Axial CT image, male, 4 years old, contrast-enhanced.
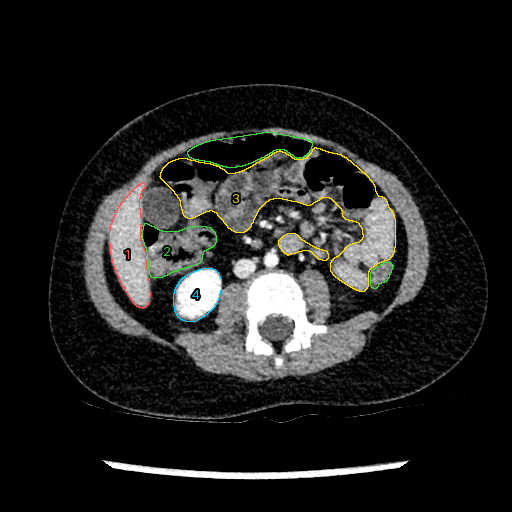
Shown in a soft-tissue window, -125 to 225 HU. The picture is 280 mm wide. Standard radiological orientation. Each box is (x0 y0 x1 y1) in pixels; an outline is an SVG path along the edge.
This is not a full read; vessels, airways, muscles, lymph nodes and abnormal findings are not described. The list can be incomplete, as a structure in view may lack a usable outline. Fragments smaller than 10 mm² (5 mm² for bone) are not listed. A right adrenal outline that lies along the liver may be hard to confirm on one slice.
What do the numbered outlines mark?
1: liver
2: large bowel
3: small bowel
4: right kidney
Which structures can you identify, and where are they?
- Liver: outline M141 182L145 186L139 199L140 239L145 251L150 292L149 302L142 308L132 302L122 286L112 263L109 243L110 224L118 206Z
- Gallbladder: (141 187 179 229)
- Large bowel: outline M144 223L163 231H178L192 226L210 227L215 232L216 242L203 252L199 263L154 278L149 274L147 252L142 239Z; outline M262 132H275L305 138L312 142V146L303 157L296 158L283 149H277L251 163L236 167H226L209 161L193 159L187 154V151L192 147L209 140Z; (370 262 393 288)
- Small bowel: outline M314 147L341 154L356 165L373 182L377 194L386 199L394 214V252L389 259L369 270L368 286L364 291L350 287L330 271L331 260L363 236L359 224L345 219L341 209L330 198L323 197L310 205L281 198L270 199L258 210L246 231L235 232L211 210L192 218L185 217L179 199L159 176L168 162L178 158L210 163L234 173L279 150L295 159H302Z; outline M287 233H295L311 245L326 250L328 253V258L326 260L318 259L308 250H303L287 255L281 250L278 245V240Z
- Right kidney: (173 268 221 321)
- Bone: outline M270 273L289 276L301 291V298L305 302L306 320L312 325L326 328L324 332L313 333L310 336L308 347L301 346L298 350L286 351L285 347L294 338L295 322L287 315L272 312L256 324L260 339L271 348L272 352L266 355L247 350L246 339L249 333L247 311L250 306L248 291L256 279Z; (276 358 282 366)
- Body surface (skin): outline M242 84L309 88L338 96L370 112L417 156L469 228L486 272L485 316L467 354L428 387L403 399L367 406L288 405L220 421H182L139 415L112 405L86 389L65 364L50 328L48 290L58 225L79 173L118 129L144 112L180 96Z